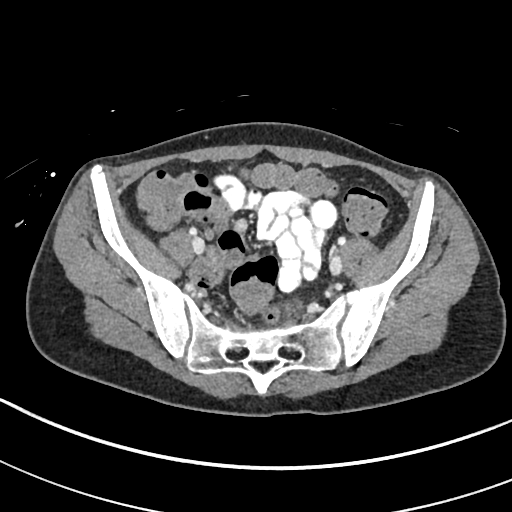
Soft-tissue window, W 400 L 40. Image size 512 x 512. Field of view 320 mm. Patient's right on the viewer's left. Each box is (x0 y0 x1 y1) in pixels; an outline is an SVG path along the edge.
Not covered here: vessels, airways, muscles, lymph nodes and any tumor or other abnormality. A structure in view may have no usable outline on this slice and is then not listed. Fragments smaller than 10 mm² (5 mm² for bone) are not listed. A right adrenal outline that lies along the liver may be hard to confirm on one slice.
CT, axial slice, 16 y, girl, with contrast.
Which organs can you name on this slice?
Large intestine and small intestine.
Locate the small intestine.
Outline M192 169L214 175L232 174L263 195L275 190H292L307 198L331 202L338 217L321 244L318 275L311 281L304 278L289 293L278 289L282 263L272 240L255 238L257 212L254 209H238L228 225L217 233L208 223L190 216L183 218L177 175Z; (234 217 247 232); about 35.2 cm² on this slice.
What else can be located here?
Large intestine: (135 169 180 231); outline M225 228L239 232L252 253H272L278 258L279 274L270 301L273 304L298 297L302 303L298 315L270 324L262 319L260 313L246 314L228 294L229 268L210 291H203L189 281L187 273L192 262L206 251L208 244Z; (238 162 339 197); (340 184 389 239); about 46.9 cm² on this slice
Skeleton: outline M96 165L101 167L105 176L121 236L137 261L187 295L210 324L233 333L310 324L341 296L345 299L349 292L389 279L408 252L424 188L426 182H431L434 203L428 240L421 259L391 291L370 344L355 363L346 365L342 327L351 307L346 301L343 314L335 325L340 347L335 365L316 372L304 368L287 369L269 383L265 392L260 393L252 379L242 371L223 374L218 371H190L186 365L188 352L184 350L181 356L176 357L162 343L141 278L108 243L101 229L90 177Z with a hole M184 300L188 304L193 326L192 339L189 342L187 341L189 334L183 309Z with a hole M245 345L250 351L245 359L229 362L224 357L226 348L240 349Z with a hole M280 346L299 350L300 358L292 361L278 357Z with a hole M266 359L280 362L266 374L256 372L247 364L250 360L259 363Z
Outer skin contour: outline M242 122H286L324 130L443 178L477 225L497 269L507 313V330L493 364L472 381L458 387L387 407L343 415L288 414L250 419L169 407L91 381L47 359L36 348L28 331L26 290L46 229L74 175L97 158L139 150L198 130Z